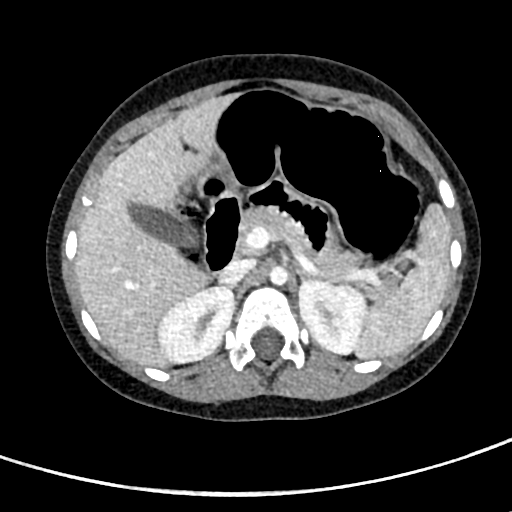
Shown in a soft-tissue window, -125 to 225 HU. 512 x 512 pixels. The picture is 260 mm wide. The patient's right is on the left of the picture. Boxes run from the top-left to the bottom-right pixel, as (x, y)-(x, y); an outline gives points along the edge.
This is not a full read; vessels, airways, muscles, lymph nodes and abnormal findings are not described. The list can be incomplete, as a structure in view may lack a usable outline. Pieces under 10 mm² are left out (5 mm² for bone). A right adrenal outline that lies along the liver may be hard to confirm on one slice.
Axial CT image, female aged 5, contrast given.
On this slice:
The liver is at outline (226, 94) (231, 94) (211, 126) (211, 158) (172, 201) (157, 205) (136, 198) (123, 200) (127, 218) (138, 232) (171, 248) (208, 277) (202, 286) (171, 304) (159, 316) (155, 344) (160, 358) (167, 365) (146, 365) (116, 350) (103, 336) (86, 307) (77, 275) (80, 230) (108, 170) (125, 150) (170, 118). The gallbladder is at outline (127, 200) (141, 202) (176, 214) (196, 231) (199, 244) (195, 247) (180, 248) (160, 241) (143, 232) (131, 221) (126, 205). Right kidney at outline (216, 286) (229, 288) (234, 296) (231, 322) (220, 344) (203, 359) (179, 364) (169, 363) (162, 357) (157, 339) (163, 315) (192, 294). Large bowel at (169, 193)-(202, 221); (185, 249)-(200, 265). The stomach is at outline (266, 87) (281, 88) (307, 100) (350, 109) (370, 118) (381, 128) (397, 165) (422, 186) (417, 224) (399, 254) (382, 263) (371, 263) (355, 255) (343, 245) (329, 211) (291, 188) (277, 175) (272, 175) (258, 187) (211, 200) (198, 194) (198, 175) (216, 154) (213, 140) (216, 120) (235, 94). Duodenum at (203, 194)-(241, 276). Pancreas at outline (251, 209) (267, 210) (286, 219) (297, 231) (306, 250) (311, 254) (323, 258) (337, 257) (350, 262) (355, 268) (345, 274) (329, 277) (321, 272) (301, 250) (275, 236) (261, 225) (254, 225) (245, 238) (246, 242) (254, 249) (253, 253) (251, 255) (242, 255) (238, 249) (241, 225) (244, 213); outline (388, 276) (395, 277) (398, 280) (398, 283) (387, 294) (384, 300) (379, 305) (372, 303) (362, 289) (353, 285) (353, 282) (361, 281) (365, 282) (374, 288). Small bowel: outline (273, 178) (278, 179) (292, 191) (329, 214) (342, 250) (339, 253) (319, 255) (313, 252) (308, 248) (296, 225) (285, 215) (270, 208) (246, 204) (246, 192) (261, 188). The vertebral canal is at (252, 327)-(284, 360). The left kidney is at outline (307, 279) (321, 279) (334, 285) (349, 286) (364, 294) (365, 317) (356, 345) (349, 354) (342, 355) (328, 351) (309, 335) (299, 308) (299, 288). The spleen is at outline (433, 203) (443, 209) (450, 234) (449, 271) (441, 299) (408, 349) (388, 357) (359, 358) (356, 350) (368, 310) (381, 306) (415, 266) (420, 224) (427, 208). The bone is at (66, 234)-(76, 256); (82, 313)-(97, 336); (148, 369)-(166, 380); outline (263, 288) (272, 288) (284, 296) (297, 327) (307, 335) (306, 339) (300, 343) (303, 354) (303, 361) (300, 365) (282, 355) (284, 336) (277, 328) (268, 323) (257, 329) (250, 338) (253, 356) (241, 368) (236, 368) (232, 363) (226, 335) (236, 329) (247, 298) (253, 292); (356, 361)-(378, 371); (424, 313)-(441, 336); (440, 183)-(453, 205); (450, 243)-(461, 264). Body surface (skin): outline (241, 53) (317, 56) (348, 64) (375, 76) (413, 108) (452, 158) (467, 184) (477, 215) (481, 249) (479, 276) (471, 307) (455, 340) (436, 366) (395, 395) (357, 409) (308, 420) (216, 421) (181, 415) (138, 403) (108, 387) (84, 364) (62, 328) (48, 285) (46, 237) (54, 202) (75, 161) (112, 111) (144, 84) (195, 60).